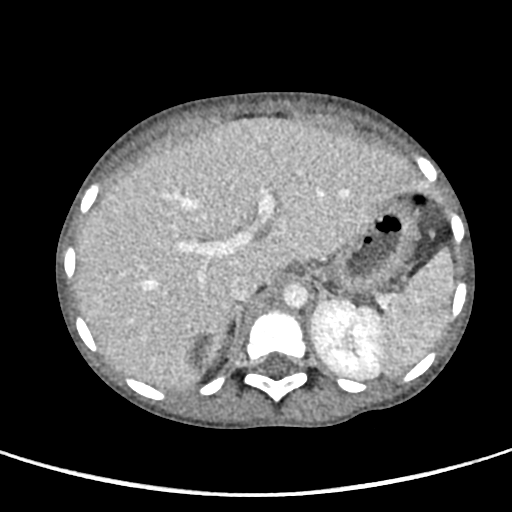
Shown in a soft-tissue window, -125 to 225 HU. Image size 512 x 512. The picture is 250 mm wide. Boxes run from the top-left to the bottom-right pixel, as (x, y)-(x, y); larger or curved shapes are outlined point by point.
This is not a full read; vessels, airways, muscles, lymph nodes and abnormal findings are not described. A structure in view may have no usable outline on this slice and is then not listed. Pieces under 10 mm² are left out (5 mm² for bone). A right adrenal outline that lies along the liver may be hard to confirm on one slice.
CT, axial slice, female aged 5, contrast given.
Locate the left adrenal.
At (319, 290)-(336, 299).
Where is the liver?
Outline (245, 118) (273, 118) (308, 124) (375, 145) (405, 160) (440, 199) (416, 191) (395, 193) (341, 248) (319, 257) (294, 261) (265, 281) (249, 275) (234, 278) (229, 294) (235, 302) (235, 312) (228, 323) (222, 331) (200, 333) (189, 344) (188, 356) (197, 372) (197, 380) (191, 388) (168, 389) (128, 376) (106, 360) (78, 305) (76, 245) (81, 226) (104, 193) (135, 168) (196, 136).
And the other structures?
- Vertebral canal: (265, 355)-(289, 377)
- Spleen: outline (442, 248) (446, 248) (451, 257) (453, 286) (449, 314) (443, 330) (433, 346) (411, 368) (400, 375) (387, 376) (381, 366) (380, 348) (381, 325) (388, 306) (403, 294) (408, 281)
- Stomach: outline (392, 201) (403, 203) (413, 218) (415, 240) (409, 258) (397, 274) (381, 287) (365, 291) (343, 288) (336, 278) (336, 259) (375, 214)
- Large bowel: (409, 193)-(429, 207)
- Right adrenal: (226, 309)-(244, 358)
- Right kidney: (201, 333)-(226, 371)
- Left kidney: outline (332, 300) (347, 300) (358, 307) (364, 305) (377, 312) (380, 326) (380, 372) (376, 378) (359, 380) (339, 376) (330, 371) (318, 357) (310, 332) (311, 319) (318, 304)
- Bone: (64, 248)-(75, 276); (76, 318)-(96, 350); (81, 186)-(98, 212); (127, 379)-(163, 399); (200, 377)-(223, 394); outline (251, 373) (265, 376) (275, 381) (281, 380) (293, 374) (304, 373) (306, 376) (306, 380) (301, 385) (286, 392) (276, 400) (264, 390) (246, 383) (245, 378) (248, 374); (248, 312)-(305, 359); (338, 379)-(365, 392); (404, 353)-(434, 381); (418, 158)-(436, 181); (451, 215)-(463, 241); (453, 284)-(465, 315)
- Body surface (skin): outline (261, 91) (317, 92) (360, 102) (391, 119) (426, 149) (455, 191) (469, 227) (475, 273) (471, 312) (461, 339) (445, 366) (428, 385) (401, 403) (322, 427) (223, 430) (191, 426) (138, 407) (107, 385) (85, 361) (68, 331) (60, 308) (56, 287) (58, 240) (70, 206) (88, 173) (103, 153) (131, 127) (183, 102)